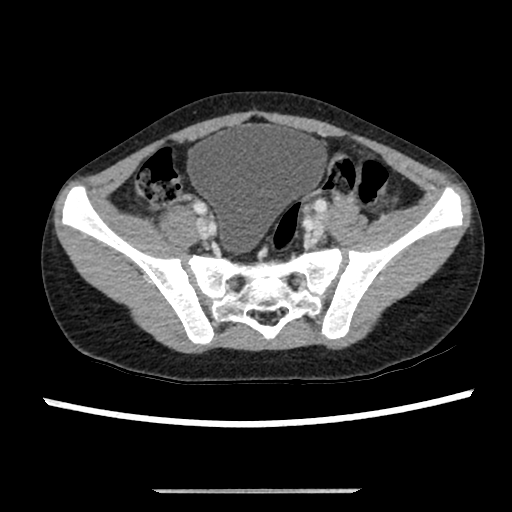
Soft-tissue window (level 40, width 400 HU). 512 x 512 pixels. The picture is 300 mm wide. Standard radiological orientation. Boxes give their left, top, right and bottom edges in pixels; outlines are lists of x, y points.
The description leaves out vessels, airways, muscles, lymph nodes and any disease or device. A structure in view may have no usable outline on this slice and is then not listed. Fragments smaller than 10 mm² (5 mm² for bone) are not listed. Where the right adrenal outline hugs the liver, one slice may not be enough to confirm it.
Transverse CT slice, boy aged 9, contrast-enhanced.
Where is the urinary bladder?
Outline (248, 123) (278, 125) (307, 134) (325, 146) (327, 160) (317, 185) (291, 201) (274, 218) (252, 250) (239, 254) (222, 245) (214, 208) (192, 185) (186, 161) (196, 143) (226, 128).
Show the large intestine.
Outline (166, 144) (170, 144) (173, 148) (174, 165) (182, 182) (181, 196) (179, 201) (158, 208) (150, 208) (138, 197) (134, 188) (133, 175) (143, 160); outline (339, 152) (358, 162) (369, 157) (387, 166) (397, 180) (395, 202) (386, 212) (376, 214) (365, 210) (357, 200) (337, 203) (327, 192) (322, 192) (303, 204) (297, 235) (292, 244) (283, 251) (275, 251) (270, 242) (270, 235) (280, 216) (295, 201) (322, 185) (332, 157).
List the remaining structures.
Skeleton: outline (78, 186) (83, 188) (100, 219) (126, 243) (154, 258) (179, 260) (213, 331) (209, 341) (196, 343) (191, 340) (178, 315) (158, 287) (129, 256) (63, 222) (62, 213) (66, 198) (69, 192); outline (332, 249) (340, 252) (341, 261) (336, 275) (318, 295) (318, 311) (291, 319) (272, 337) (266, 337) (246, 323) (216, 318) (212, 309) (214, 299) (200, 288) (189, 264) (192, 257) (200, 256) (220, 258) (238, 267) (252, 268) (285, 264) (304, 254) with a hole (291, 271) (306, 276) (308, 287) (305, 290) (294, 293) (285, 287) (280, 278) with a hole (235, 273) (247, 275) (252, 280) (240, 293) (228, 294) (225, 281) with a hole (280, 306) (286, 307) (288, 313) (274, 326) (262, 326) (246, 315) (252, 308) (273, 309); outline (447, 188) (459, 197) (461, 223) (428, 233) (401, 249) (376, 274) (363, 293) (345, 334) (336, 338) (328, 337) (322, 331) (322, 326) (340, 277) (348, 264) (349, 252) (374, 252) (389, 246) (413, 229) (430, 212)
Outer skin contour: outline (247, 90) (290, 92) (327, 102) (429, 152) (450, 166) (466, 183) (475, 200) (483, 230) (481, 277) (463, 317) (432, 350) (382, 371) (339, 382) (193, 385) (115, 369) (82, 354) (67, 340) (50, 309) (40, 260) (46, 221) (62, 186) (83, 166) (166, 114) (207, 96)